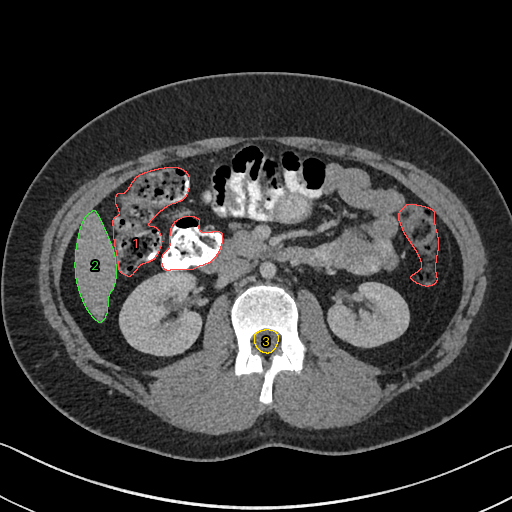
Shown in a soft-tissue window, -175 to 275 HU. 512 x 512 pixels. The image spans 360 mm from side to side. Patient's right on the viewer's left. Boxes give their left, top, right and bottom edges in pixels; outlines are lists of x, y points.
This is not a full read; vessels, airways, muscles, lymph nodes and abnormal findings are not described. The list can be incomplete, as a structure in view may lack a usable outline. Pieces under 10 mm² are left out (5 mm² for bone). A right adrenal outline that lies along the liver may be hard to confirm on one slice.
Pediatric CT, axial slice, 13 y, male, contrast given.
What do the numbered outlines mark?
1: large bowel
2: liver
3: vertebral canal
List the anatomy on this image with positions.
Liver at outline (92, 210) (96, 211) (103, 224) (113, 248) (116, 264) (115, 283) (108, 297) (107, 313) (101, 322) (91, 316) (82, 301) (74, 267) (79, 229) (84, 217). Large bowel at outline (164, 167) (178, 167) (186, 171) (189, 176) (187, 194) (182, 200) (165, 207) (150, 221) (148, 224) (156, 227) (161, 235) (159, 251) (154, 259) (141, 264) (133, 274) (127, 276) (118, 269) (114, 246) (112, 220) (119, 213) (115, 196) (123, 193) (139, 174); left=161, top=215, right=222, bottom=270; left=398, top=204, right=438, bottom=286. Right kidney: outline (168, 271) (190, 272) (195, 276) (196, 283) (191, 292) (176, 302) (160, 321) (170, 323) (195, 311) (200, 315) (202, 323) (199, 335) (186, 350) (175, 355) (156, 356) (130, 345) (120, 329) (119, 313) (124, 301) (139, 283). The small bowel is at outline (248, 143) (259, 145) (268, 155) (276, 156) (286, 148) (294, 148) (303, 156) (314, 155) (326, 162) (338, 162) (343, 167) (360, 168) (369, 174) (372, 188) (398, 189) (405, 201) (396, 213) (399, 226) (392, 239) (399, 256) (397, 267) (391, 271) (381, 269) (372, 275) (358, 276) (342, 268) (323, 267) (318, 263) (310, 249) (312, 247) (332, 242) (346, 229) (375, 218) (370, 211) (349, 206) (336, 191) (314, 199) (313, 214) (303, 223) (280, 224) (250, 218) (216, 217) (210, 207) (199, 202) (200, 192) (209, 186) (212, 167) (227, 161). Duodenum: outline (227, 238) (235, 242) (239, 248) (239, 254) (224, 261) (219, 266) (217, 272) (214, 274) (201, 271) (200, 268) (209, 265) (216, 259) (220, 253) (224, 240); left=262, top=246, right=317, bottom=265. The pancreas is at outline (238, 230) (246, 230) (256, 240) (265, 244) (266, 246) (263, 247) (260, 251) (260, 256) (263, 259) (263, 261) (258, 257) (246, 257) (241, 254) (240, 246) (232, 236). Vertebral canal: left=254, top=329, right=278, bottom=353. Left kidney: outline (367, 281) (381, 282) (395, 290) (406, 302) (410, 314) (409, 325) (402, 335) (373, 348) (361, 348) (343, 341) (331, 331) (327, 322) (328, 310) (336, 304) (349, 306) (357, 316) (360, 314) (360, 308) (370, 312) (374, 310) (371, 301) (357, 289) (359, 284). Bone at outline (256, 286) (280, 288) (294, 301) (297, 309) (297, 336) (304, 348) (301, 369) (298, 372) (280, 370) (273, 377) (271, 401) (268, 403) (261, 401) (260, 395) (274, 356) (283, 353) (282, 336) (279, 332) (264, 327) (249, 339) (251, 353) (261, 360) (260, 372) (239, 375) (235, 372) (239, 347) (231, 311) (236, 300) (245, 291). Body surface (skin): outline (232, 72) (313, 74) (354, 82) (394, 96) (454, 134) (484, 166) (510, 206) (510, 356) (486, 388) (441, 425) (397, 443) (346, 455) (266, 447) (218, 461) (186, 461) (113, 441) (85, 429) (49, 403) (20, 367) (1, 322) (1, 255) (20, 203) (44, 164) (81, 127) (133, 96) (189, 78).